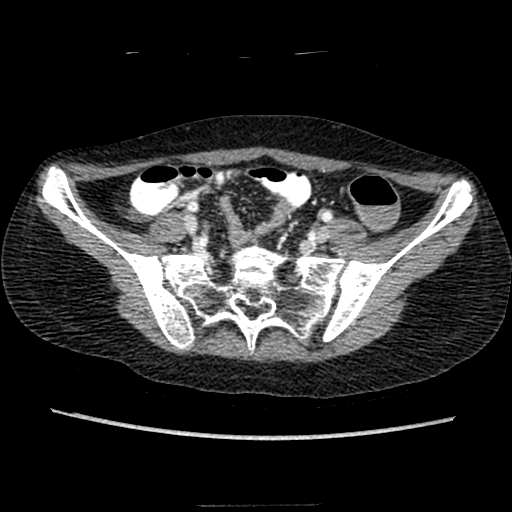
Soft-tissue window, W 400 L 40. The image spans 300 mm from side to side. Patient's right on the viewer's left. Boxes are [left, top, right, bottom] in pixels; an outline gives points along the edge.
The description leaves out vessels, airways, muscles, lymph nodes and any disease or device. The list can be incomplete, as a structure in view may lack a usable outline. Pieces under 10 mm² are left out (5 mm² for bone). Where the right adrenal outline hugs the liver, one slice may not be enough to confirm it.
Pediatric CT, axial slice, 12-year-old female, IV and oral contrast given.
On this slice:
| Organ or tissue | Where |
|---|---|
| Large intestine | [127, 206, 147, 222]; [347, 174, 400, 231] |
| Small intestine | outline 155,164 200,164 215,169 239,169 241,172 232,180 220,185 186,179 182,183 182,188 186,192 202,186 207,186 209,192 157,215 149,216 140,212 130,203 130,188 144,168; outline 258,165 272,165 303,172 309,180 311,192 308,199 282,223 235,250 230,243 228,223 218,201 221,196 228,194 239,221 247,230 267,221 274,211 275,199 265,187 245,173 248,168 |
| Bones | outline 52,167 63,172 75,202 97,230 125,252 157,257 163,272 162,287 183,307 188,318 193,335 190,343 178,347 167,338 158,324 137,274 128,261 114,247 60,211 44,197 42,190; outline 200,253 204,253 207,256 206,259 203,260 203,270 207,279 204,279 202,281 204,283 196,282 187,285 182,290 182,294 190,298 193,302 192,303 189,299 178,295 179,285 177,283 172,284 166,277 165,269 167,263 164,262 162,258 164,256 170,255 194,255; outline 239,293 243,295 248,302 244,299 237,297 234,300 234,304 249,320 255,320 260,315 266,314 272,309 272,305 269,302 264,300 261,302 262,298 268,298 274,302 275,309 273,313 269,315 266,319 268,320 275,317 279,318 293,331 282,325 266,325 258,331 255,337 253,348 250,349 244,333 234,319 230,317 225,317 216,321 206,323 206,316 211,317 219,312 228,312 236,316 237,313 230,305 229,300 234,294; [234, 247, 282, 285]; outline 306,254 310,257 341,259 343,261 343,264 334,280 335,289 330,298 329,308 325,313 323,310 325,296 318,293 317,292 320,291 318,289 309,289 303,287 301,283 304,276 298,271 298,262; outline 316,314 319,314 321,317 314,321 307,331 304,329 305,326; outline 463,180 469,185 468,193 471,196 465,209 401,255 380,277 357,316 332,339 324,340 324,334 340,298 342,289 339,280 350,262 355,260 366,264 382,264 389,261 425,230 440,210 450,188 |
| Skin surface | outline 233,114 297,114 341,122 416,150 448,158 470,170 481,183 510,241 511,250 510,299 499,328 489,342 468,359 426,381 375,393 311,399 254,393 227,395 158,383 120,363 59,347 33,333 16,316 1,292 0,249 1,233 36,169 47,158 63,150 105,145 178,124 |